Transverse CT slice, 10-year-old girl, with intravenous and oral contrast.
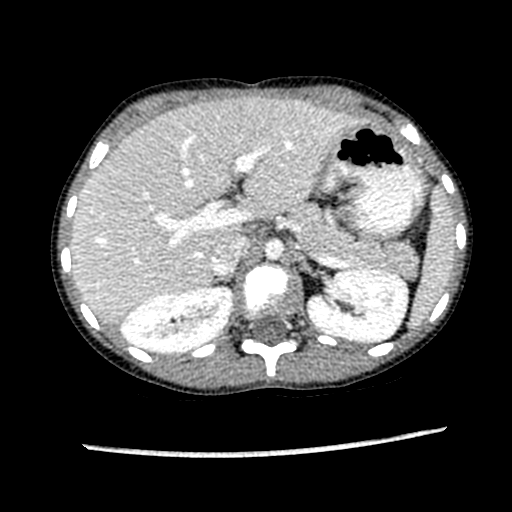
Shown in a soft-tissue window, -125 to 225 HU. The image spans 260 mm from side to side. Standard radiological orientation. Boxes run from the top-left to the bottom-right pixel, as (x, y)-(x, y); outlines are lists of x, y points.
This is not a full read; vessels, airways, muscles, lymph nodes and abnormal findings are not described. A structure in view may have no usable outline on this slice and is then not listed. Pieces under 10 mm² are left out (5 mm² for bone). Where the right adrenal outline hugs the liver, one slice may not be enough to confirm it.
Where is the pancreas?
Outline (310, 201) (318, 205) (322, 216) (330, 225) (356, 240) (370, 244) (396, 242) (410, 244) (418, 256) (416, 278) (411, 280) (397, 272) (374, 265) (342, 263) (324, 254) (305, 250) (290, 228) (289, 214).
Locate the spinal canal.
Outline (266, 316) (274, 316) (279, 318) (284, 323) (286, 330) (284, 335) (280, 339) (273, 342) (263, 342) (259, 340) (255, 335) (255, 324) (261, 318).
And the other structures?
Liver: outline (232, 97) (295, 99) (362, 116) (365, 121) (348, 126) (336, 135) (313, 187) (300, 202) (275, 217) (247, 227) (241, 256) (230, 276) (196, 289) (149, 295) (116, 326) (108, 325) (85, 301) (73, 273) (72, 231) (82, 189) (107, 156) (141, 125) (183, 106)
Spleen: outline (436, 184) (444, 189) (452, 213) (454, 225) (453, 266) (447, 284) (430, 313) (418, 326) (407, 331) (424, 263) (432, 219) (431, 192)
Stomach: outline (362, 125) (385, 128) (398, 136) (419, 161) (425, 175) (423, 193) (409, 225) (398, 233) (374, 239) (358, 233) (352, 225) (352, 189) (345, 182) (332, 187) (320, 183) (337, 138) (345, 131)
Small intestine: outline (336, 194) (344, 194) (348, 199) (348, 215) (350, 225) (347, 228) (343, 228) (331, 223) (325, 215) (326, 205) (330, 199)
Right kidney: outline (217, 286) (227, 287) (232, 292) (229, 316) (220, 333) (202, 345) (178, 353) (160, 353) (129, 342) (120, 331) (125, 319) (149, 298) (186, 294)
Left kidney: outline (356, 268) (391, 272) (403, 279) (407, 286) (407, 306) (399, 327) (390, 337) (377, 343) (358, 343) (324, 333) (312, 323) (306, 310) (308, 299) (322, 294) (337, 272)
Bones: (61, 248)-(71, 271); (67, 196)-(76, 216); (80, 304)-(98, 328); (90, 142)-(108, 167); (129, 347)-(151, 361); (193, 344)-(213, 357); outline (246, 340) (252, 340) (254, 342) (261, 343) (269, 347) (273, 347) (282, 342) (288, 342) (293, 344) (295, 348) (290, 352) (281, 353) (278, 356) (275, 362) (275, 371) (273, 375) (269, 375) (267, 372) (264, 358) (258, 353) (248, 353) (242, 347) (243, 343); outline (258, 266) (270, 266) (273, 268) (281, 269) (285, 274) (285, 280) (283, 283) (282, 290) (280, 292) (269, 292) (265, 298) (266, 300) (258, 305) (255, 304) (253, 306) (255, 309) (253, 309) (248, 306) (246, 298) (246, 276); (319, 335)-(335, 345); (369, 343)-(392, 356); (401, 124)-(419, 143); (430, 294)-(448, 320); (442, 175)-(453, 192); (456, 224)-(465, 247)
Skin surface: outline (301, 75) (346, 78) (377, 90) (419, 123) (456, 172) (469, 204) (473, 242) (465, 284) (449, 319) (425, 346) (398, 365) (358, 383) (329, 389) (262, 389) (232, 395) (192, 395) (153, 385) (110, 363) (87, 343) (66, 313) (56, 289) (50, 258) (52, 222) (58, 198) (86, 144) (118, 104) (155, 84) (191, 78) (249, 82)